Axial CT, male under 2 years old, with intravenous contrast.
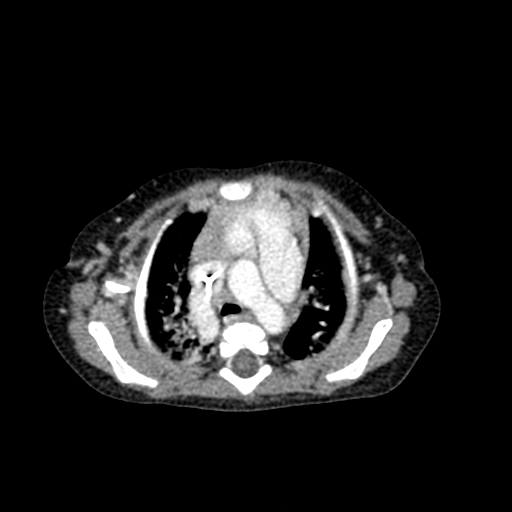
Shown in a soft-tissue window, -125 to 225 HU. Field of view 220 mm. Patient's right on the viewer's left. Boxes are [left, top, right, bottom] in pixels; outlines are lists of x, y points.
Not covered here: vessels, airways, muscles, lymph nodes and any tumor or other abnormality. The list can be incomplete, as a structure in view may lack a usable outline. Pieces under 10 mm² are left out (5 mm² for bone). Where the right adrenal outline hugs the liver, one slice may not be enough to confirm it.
Anatomy:
[{"structure": "spinal canal", "location": ["[233, 350, 257, 378]"]},
{"structure": "right lung", "location": ["outline 185,213 201,214 203,221 191,243 186,261 177,278 174,282 168,283 162,292 163,297 171,302 172,307 161,315 159,332 163,340 160,341 152,333 146,313 150,294 149,279 154,256 162,237 176,219"]},
{"structure": "left lung", "location": ["outline 315,220 319,220 327,229 339,260 344,312 340,323 332,331 319,330 313,335 309,352 298,359 285,352 284,340 305,308 324,307 318,290 313,285 305,285 303,282 311,227"]},
{"structure": "heart", "location": ["outline 255,202 277,204 296,213 304,239 305,260 298,296 292,302 275,298 257,262 246,255 234,256 226,240 226,209"]},
{"structure": "thymus", "location": ["outline 213,218 230,255 230,258 224,260 217,260 212,258 202,261 192,267 191,258 195,242 202,228"]},
{"structure": "esophagus", "location": ["[235, 313, 251, 320]"]},
{"structure": "skeleton", "location": ["outline 93,321 101,322 105,326 112,338 114,347 119,356 130,367 138,373 157,382 153,387 136,382 123,382 119,379 114,371 111,362 99,348 96,340 89,331 88,326", "outline 167,220 171,221 162,230 159,239 153,249 145,280 145,294 143,297 142,317 145,334 147,338 146,340 140,332 138,322 136,319 136,312 134,308 136,285 152,246 155,234", "[220, 184, 250, 199]", "[220, 323, 267, 357]", "outline 264,365 269,366 271,370 270,372 251,391 247,393 243,393 220,374 220,371 222,369 227,368 236,376 246,379 255,375", "[313, 208, 322, 215]", "outline 386,319 390,319 392,324 379,345 368,357 367,362 361,373 355,378 343,378 330,381 328,380 326,377 328,374 343,369 355,361 361,355 368,344 374,326 379,321", "outline 336,226 338,227 339,232 345,241 345,245 350,253 355,279 353,285 352,279 349,274 344,250 342,248 342,244 336,231"]},
{"structure": "outer skin contour", "location": ["outline 286,159 317,162 350,176 416,239 437,289 440,308 429,342 403,380 389,391 372,397 247,412 133,403 109,397 86,383 54,346 43,315 47,283 81,230 139,186 165,172 185,167 237,167"]}]